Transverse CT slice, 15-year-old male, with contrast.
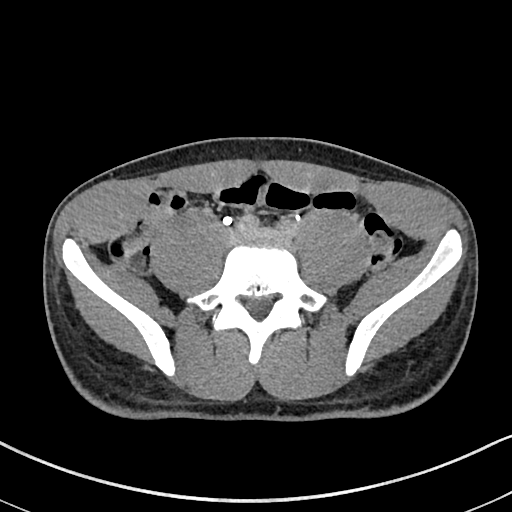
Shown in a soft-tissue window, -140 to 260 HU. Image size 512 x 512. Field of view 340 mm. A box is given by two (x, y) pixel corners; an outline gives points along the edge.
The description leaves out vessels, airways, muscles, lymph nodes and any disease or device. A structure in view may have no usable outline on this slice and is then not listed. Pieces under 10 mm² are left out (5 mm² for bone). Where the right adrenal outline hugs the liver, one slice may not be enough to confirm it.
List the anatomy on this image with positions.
[{"structure": "small intestine", "location": ["outline (256, 173) (263, 173) (276, 182) (303, 192) (349, 190) (356, 196) (357, 204) (352, 210) (306, 208) (290, 212) (263, 207) (238, 209) (220, 204) (213, 199) (213, 195) (218, 189) (236, 186)"]},
{"structure": "large intestine", "location": ["outline (172, 188) (180, 188) (186, 193) (187, 204) (180, 213) (166, 219) (155, 228) (152, 239) (151, 272) (148, 276) (140, 275) (110, 256) (108, 242) (114, 235) (133, 222) (152, 190)", "(361, 210)-(403, 271)"]},
{"structure": "bones", "location": ["outline (67, 239) (74, 241) (93, 272) (110, 289) (147, 314) (161, 328) (168, 341) (169, 352) (173, 360) (174, 372) (172, 375) (166, 374) (156, 365) (143, 336) (134, 324) (120, 311) (94, 293) (67, 268) (62, 256) (62, 247)", "outline (239, 246) (288, 251) (296, 262) (300, 279) (325, 298) (316, 310) (299, 307) (300, 324) (296, 327) (274, 330) (266, 338) (255, 363) (249, 360) (250, 340) (241, 328) (217, 330) (214, 327) (213, 318) (222, 308) (220, 302) (205, 310) (188, 301) (219, 281) (228, 254) with a hole (273, 292) (279, 292) (283, 297) (261, 322) (254, 320) (234, 298) (238, 294) (259, 296)", "outline (449, 230) (455, 230) (460, 237) (462, 251) (459, 259) (430, 286) (387, 317) (370, 340) (359, 367) (354, 373) (348, 375) (346, 373) (348, 351) (360, 322) (421, 273)"]},
{"structure": "skin surface", "location": ["outline (234, 136) (287, 136) (343, 146) (429, 178) (449, 190) (463, 204) (471, 218) (477, 241) (479, 275) (475, 310) (465, 348) (455, 369) (444, 385) (425, 402) (396, 415) (368, 419) (137, 420) (99, 409) (72, 385) (52, 343) (42, 292) (44, 240) (52, 214) (76, 187) (120, 164) (182, 144)"]}]